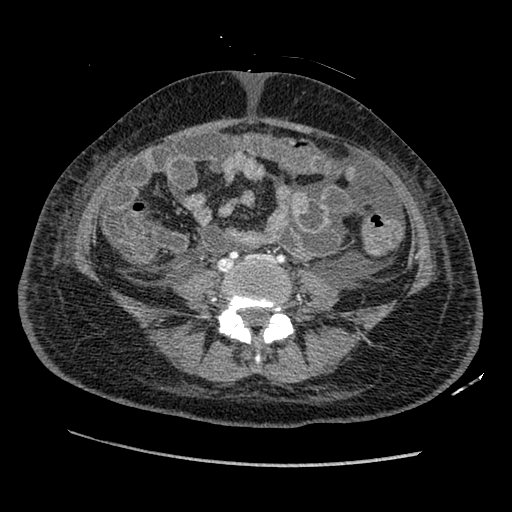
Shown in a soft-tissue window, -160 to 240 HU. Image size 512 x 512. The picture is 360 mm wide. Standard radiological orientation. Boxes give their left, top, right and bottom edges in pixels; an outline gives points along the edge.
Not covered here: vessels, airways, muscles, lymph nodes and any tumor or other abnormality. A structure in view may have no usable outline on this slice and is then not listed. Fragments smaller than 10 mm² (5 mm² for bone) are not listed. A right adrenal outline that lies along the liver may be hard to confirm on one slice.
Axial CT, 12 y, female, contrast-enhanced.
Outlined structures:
- Large intestine: outline (132, 200) (146, 202) (163, 225) (163, 236) (157, 253) (147, 263) (134, 263) (124, 258) (107, 241) (100, 227) (101, 217) (105, 210) (120, 208); outline (243, 132) (254, 132) (276, 138) (294, 137) (308, 140) (321, 150) (327, 164) (323, 171) (316, 175) (285, 171) (277, 161) (251, 154) (240, 147) (236, 139); outline (375, 209) (389, 210) (394, 213) (404, 225) (404, 237) (400, 247) (391, 255) (384, 258) (375, 258) (368, 255) (362, 247) (360, 238) (362, 219) (367, 213)
- Small intestine: outline (176, 157) (188, 159) (195, 168) (193, 182) (183, 189) (183, 194) (203, 197) (199, 204) (211, 217) (207, 223) (219, 228) (230, 224) (239, 233) (263, 235) (266, 232) (276, 204) (274, 190) (279, 183) (293, 186) (333, 184) (340, 187) (354, 198) (357, 205) (354, 216) (341, 222) (346, 232) (343, 247) (334, 257) (300, 264) (284, 249) (273, 244) (250, 251) (231, 247) (221, 253) (206, 250) (200, 238) (202, 226) (174, 199) (166, 183) (165, 167); outline (250, 192) (253, 193) (252, 204) (250, 206) (237, 205) (228, 215) (223, 216) (221, 214) (222, 207) (226, 202)
- Bones: outline (236, 296) (240, 296) (242, 298) (246, 297) (258, 301) (265, 300) (271, 302) (272, 304) (269, 307) (240, 307) (235, 311) (241, 317) (242, 323) (250, 333) (250, 340) (248, 343) (233, 338) (220, 331) (219, 329) (219, 317) (229, 308) (231, 305) (230, 302); outline (277, 313) (283, 314) (289, 319) (293, 331) (284, 338) (266, 342) (263, 337) (264, 330) (268, 327) (270, 323) (270, 318)
- Skin surface: outline (216, 70) (288, 72) (328, 84) (351, 96) (380, 118) (437, 177) (465, 229) (483, 310) (477, 351) (462, 377) (452, 387) (418, 407) (370, 421) (316, 423) (285, 429) (231, 427) (153, 413) (109, 401) (59, 378) (37, 357) (20, 320) (18, 284) (38, 217) (54, 184) (87, 146) (143, 99) (182, 78)